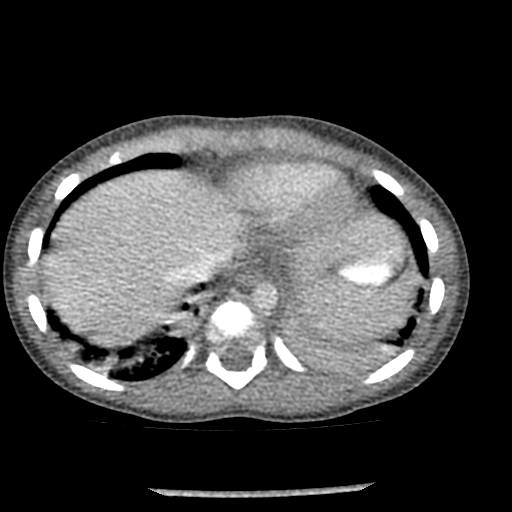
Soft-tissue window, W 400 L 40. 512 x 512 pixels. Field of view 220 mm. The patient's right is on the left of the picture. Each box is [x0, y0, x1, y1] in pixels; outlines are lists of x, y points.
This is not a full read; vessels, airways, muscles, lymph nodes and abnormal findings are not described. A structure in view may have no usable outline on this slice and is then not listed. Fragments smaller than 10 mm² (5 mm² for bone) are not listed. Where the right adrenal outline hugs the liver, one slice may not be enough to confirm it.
Pediatric CT, axial slice, 3-year-old girl, with intravenous and oral contrast.
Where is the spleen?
Outline 409,267 417,272 417,285 407,313 395,328 376,339 348,343 322,337 303,324 294,307 298,290 320,278 331,277 353,290 373,290 393,284.
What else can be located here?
- Liver: outline 148,170 182,170 207,179 245,218 248,239 218,269 192,283 155,328 117,347 101,346 73,330 50,302 45,286 45,269 51,239 65,212 90,191 116,178; outline 367,212 375,212 391,220 399,229 404,245 365,249 339,259 308,281 303,282 297,278 290,259 290,253 295,248 316,240
- Right lung: outline 146,154 171,154 178,159 178,162 172,167 147,167 135,169 98,182 81,193 58,214 61,205 66,197 84,181 109,168 124,164
- Spinal canal: [219, 340, 251, 370]
- Heart: outline 264,160 319,163 340,170 353,185 356,196 354,212 337,223 291,239 249,211 228,191 228,178 236,169
- Stomach: [334, 247, 407, 287]
- Left lung: outline 375,186 380,186 391,193 408,212 418,227 425,244 425,252 427,256 427,267 425,273 421,271 418,265 412,244 402,225 396,219 383,212 373,200 371,191; [401, 321, 411, 335]
- Bones: [28, 228, 42, 265]; [28, 295, 46, 331]; [55, 174, 79, 199]; outline 72,364 83,366 96,373 104,375 107,379 120,385 122,389 110,390 92,385 84,381 74,373 70,367; [110, 152, 120, 163]; [182, 345, 195, 366]; outline 258,346 262,346 264,349 266,363 262,369 243,386 239,388 231,386 220,377 211,372 206,365 206,362 210,354 214,353 218,357 220,365 227,371 245,371 252,365 254,352; [212, 301, 253, 336]; [275, 337, 303, 371]; outline 407,350 412,350 413,354 409,361 401,369 380,381 366,383 365,381 371,374; [373, 170, 403, 195]; [420, 219, 438, 252]; [429, 278, 444, 313]
- Skin surface: outline 180,114 296,115 324,120 357,132 384,147 435,190 460,231 467,255 469,291 459,331 443,360 425,380 389,401 324,421 275,423 228,419 166,423 90,403 59,386 35,364 20,342 1,301 1,243 20,204 52,166 86,142 132,122